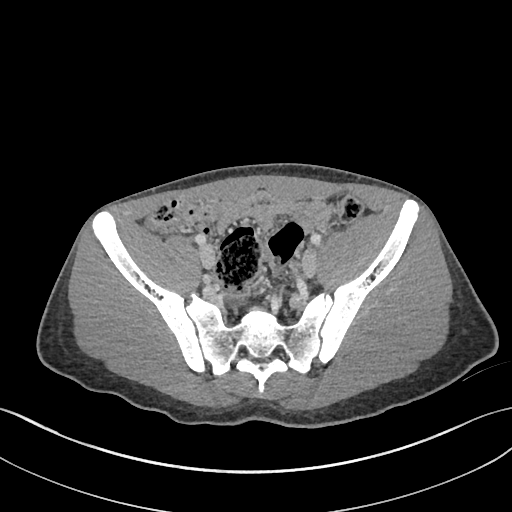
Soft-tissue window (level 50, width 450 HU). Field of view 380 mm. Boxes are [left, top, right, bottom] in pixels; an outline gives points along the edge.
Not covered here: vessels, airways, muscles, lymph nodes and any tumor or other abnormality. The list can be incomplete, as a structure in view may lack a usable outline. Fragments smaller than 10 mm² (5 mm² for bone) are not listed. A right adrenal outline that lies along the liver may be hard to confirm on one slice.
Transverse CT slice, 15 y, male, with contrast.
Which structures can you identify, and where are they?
[{"structure": "large intestine", "location": ["outline 176,197 179,197 182,201 181,218 178,229 175,232 168,235 158,235 150,232 144,225 144,219 146,216 158,206", "outline 291,218 304,228 305,237 289,264 279,274 273,277 265,261 256,283 247,293 230,293 218,285 212,272 216,259 216,244 228,230 235,226 251,224 255,227 259,239 263,241", "outline 347,194 355,196 360,199 365,206 365,210 362,215 354,222 349,224 342,224 337,220 335,210 338,200"]},
{"structure": "small intestine", "location": ["outline 260,189 289,200 327,200 333,205 331,217 325,225 310,233 290,215 279,215 275,219 273,229 264,235 260,232 258,223 250,216 235,220 217,236 207,236 192,226 182,225 184,202 193,199 234,200"]},
{"structure": "bones", "location": ["outline 406,200 413,200 419,209 405,247 388,274 363,299 334,355 323,362 318,352 311,359 309,369 303,373 289,365 285,371 275,371 265,380 262,391 254,375 239,370 236,365 243,359 255,365 277,359 287,365 290,356 282,344 278,343 267,355 258,357 241,343 229,362 228,370 219,375 214,373 211,362 205,357 202,371 192,369 155,304 124,277 92,227 97,214 108,212 135,264 154,283 183,298 185,308 191,303 193,293 218,308 227,328 237,326 245,315 254,310 271,314 281,326 293,326 315,297 327,294 333,301 337,288 369,267 390,236"]},
{"structure": "skin surface", "location": ["outline 281,163 310,164 353,172 398,186 420,199 436,219 495,326 497,347 492,356 432,395 374,417 317,429 284,427 267,421 233,425 179,423 111,393 88,389 43,363 37,350 42,315 74,241 92,214 111,202 187,176 234,166"]}]